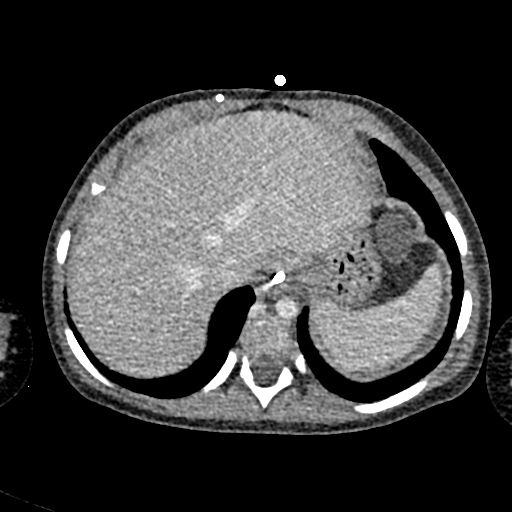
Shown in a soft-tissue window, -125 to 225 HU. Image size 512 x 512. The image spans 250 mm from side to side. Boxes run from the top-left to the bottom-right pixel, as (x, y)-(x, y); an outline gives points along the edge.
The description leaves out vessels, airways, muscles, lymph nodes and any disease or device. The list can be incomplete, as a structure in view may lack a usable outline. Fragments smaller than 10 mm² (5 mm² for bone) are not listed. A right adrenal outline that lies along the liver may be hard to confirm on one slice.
Pediatric CT, axial slice, boy aged 3, contrast given.
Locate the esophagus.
Outline (281, 253) (294, 253) (302, 256) (305, 259) (307, 266) (306, 274) (302, 279) (289, 283) (278, 289) (272, 291) (264, 290) (260, 287) (258, 282) (258, 271) (260, 266) (268, 258); 3.5 cm².
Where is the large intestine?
Outline (390, 212) (398, 213) (405, 217) (411, 227) (413, 238) (409, 253) (397, 263) (392, 263) (384, 257) (378, 247) (375, 233) (376, 224) (379, 218) (383, 214); 3.6 cm².
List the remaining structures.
Spinal canal: outline (263, 352) (273, 354) (279, 361) (279, 372) (272, 379) (260, 379) (255, 376) (252, 371) (251, 364) (254, 357)
Right lung: outline (246, 286) (253, 292) (253, 301) (247, 309) (239, 333) (232, 345) (225, 349) (227, 354) (215, 374) (198, 389) (175, 397) (157, 397) (125, 387) (105, 375) (99, 368) (99, 364) (116, 374) (134, 380) (158, 380) (177, 376) (198, 361) (208, 348) (210, 324) (218, 303) (227, 294); 9.7 cm²
Left lung: outline (375, 140) (393, 151) (432, 195) (457, 247) (463, 286) (457, 320) (447, 349) (437, 364) (395, 393) (370, 401) (354, 401) (325, 387) (309, 366) (300, 349) (297, 333) (298, 320) (304, 310) (309, 339) (321, 358) (344, 378) (366, 384) (396, 374) (424, 358) (444, 335) (453, 298) (452, 267) (448, 256) (429, 235) (419, 213) (407, 201) (388, 191) (371, 147); 16.8 cm²
Heart: outline (364, 167) (370, 168) (375, 174) (376, 178) (376, 190) (370, 199) (361, 198) (356, 190) (356, 179) (358, 172); 1.4 cm²
Liver: outline (254, 111) (296, 114) (320, 124) (338, 137) (352, 157) (354, 191) (367, 205) (369, 220) (352, 220) (316, 252) (281, 248) (266, 252) (246, 281) (227, 289) (218, 298) (208, 316) (201, 351) (182, 369) (144, 377) (113, 368) (92, 350) (80, 333) (68, 298) (68, 264) (86, 218) (134, 161) (160, 140) (200, 122); 114.7 cm²
Spleen: outline (433, 264) (437, 264) (442, 273) (440, 301) (429, 329) (415, 347) (394, 363) (377, 369) (354, 370) (338, 363) (318, 332) (316, 305) (324, 302) (354, 312) (377, 306) (405, 294); 17.5 cm²
Stomach: outline (357, 220) (363, 220) (367, 224) (380, 261) (380, 274) (376, 286) (371, 296) (356, 306) (345, 306) (320, 299) (313, 295) (307, 286) (309, 258) (322, 252); 10.7 cm²
Bones: (57, 232)-(69, 261); outline (68, 331) (73, 335) (89, 362) (104, 380) (101, 380) (94, 376) (76, 357) (68, 343) (66, 335); (92, 184)-(102, 193); outline (231, 353) (233, 353) (235, 356) (235, 362) (229, 373) (224, 380) (218, 385) (211, 389) (207, 389) (206, 387) (222, 368) (228, 356); outline (244, 359) (247, 361) (247, 364) (251, 372) (252, 380) (254, 384) (258, 387) (268, 388) (273, 386) (278, 381) (282, 371) (285, 369) (289, 371) (291, 378) (289, 382) (277, 391) (267, 403) (263, 404) (241, 375) (241, 369); (296, 357)-(303, 369); outline (420, 382) (424, 384) (423, 387) (415, 395) (401, 403) (371, 413) (363, 412) (358, 409) (358, 407) (362, 405) (380, 402); (446, 214)-(466, 253); (456, 292)-(471, 335)
Skin surface: outline (208, 88) (327, 90) (353, 94) (388, 108) (429, 143) (461, 191) (481, 235) (489, 265) (493, 312) (501, 320) (510, 318) (510, 421) (496, 410) (486, 392) (475, 386) (398, 421) (349, 433) (268, 435) (170, 427) (131, 417) (85, 397) (66, 378) (41, 335) (23, 386) (9, 400) (1, 403) (20, 384) (32, 352) (32, 337) (26, 325) (14, 311) (1, 303) (1, 299) (20, 310) (38, 332) (41, 330) (42, 266) (46, 243) (56, 213) (78, 172) (102, 139) (131, 112) (165, 96)